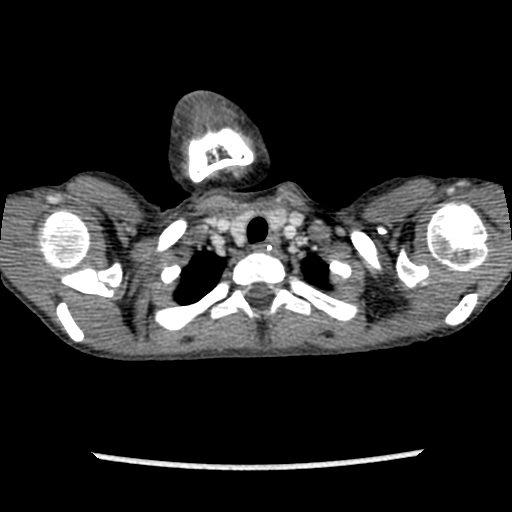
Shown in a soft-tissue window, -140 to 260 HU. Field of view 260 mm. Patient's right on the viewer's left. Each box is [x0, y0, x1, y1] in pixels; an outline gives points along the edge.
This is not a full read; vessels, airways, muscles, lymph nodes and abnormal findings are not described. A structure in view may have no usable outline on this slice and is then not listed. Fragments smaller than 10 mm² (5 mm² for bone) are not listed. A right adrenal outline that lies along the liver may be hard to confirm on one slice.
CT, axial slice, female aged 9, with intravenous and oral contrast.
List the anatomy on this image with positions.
Right lung: outline 203,250 212,252 222,258 225,261 225,265 216,283 210,290 196,301 182,304 175,299 174,295 181,283 182,271 189,264 192,257 197,252
Spinal canal: [245, 282, 273, 306]
Esophagus: [255, 236, 280, 254]
Left lung: [301, 254, 330, 288]
Skeleton: [40, 211, 89, 267]; outline 61,303 64,303 67,306 67,309 71,317 81,330 83,334 81,340 76,341 73,339 60,321 56,313 56,309; [62, 264, 121, 297]; outline 222,283 225,283 227,285 227,292 225,296 196,314 179,329 170,330 164,327 156,320 156,315 159,311 171,307 189,306 195,304 219,284; outline 178,220 182,220 185,222 186,226 184,232 171,245 163,250 159,250 158,243 161,234 167,227; [161, 265, 180, 283]; [190, 130, 251, 181]; outline 237,290 239,290 242,293 243,298 249,306 253,315 250,316 241,307 238,307 236,311 232,313 213,318 211,316 212,309 219,304 223,303; [233, 253, 284, 284]; outline 282,289 288,291 296,298 308,303 310,307 309,313 306,314 288,309 285,303 280,304 273,312 271,312 273,301 277,293; outline 294,279 327,296 354,306 356,309 354,315 347,320 340,320 331,316 322,309 315,306 302,295 296,293 292,289 291,283; [330, 260, 351, 278]; outline 355,231 363,233 372,241 375,247 376,256 379,264 378,268 368,263 356,249 351,238 352,233; outline 402,251 405,253 406,257 410,262 417,266 425,265 428,269 427,276 411,287 408,286 398,275 396,265 400,253; outline 447,204 458,206 465,204 470,207 479,218 487,234 483,242 487,248 483,261 465,271 453,269 443,263 440,258 438,259 432,254 428,246 428,225 433,215; outline 468,294 477,295 476,303 469,314 462,321 456,324 450,324 446,322 445,320 448,314
Outer skin contour: outline 200,90 225,96 252,118 267,146 274,179 293,184 324,204 345,204 381,182 404,176 474,177 493,183 510,209 510,284 461,329 443,337 376,351 122,361 90,355 67,344 1,285 2,208 20,190 96,171 122,179 158,204 174,202 179,190 168,163 171,119 178,102 187,94